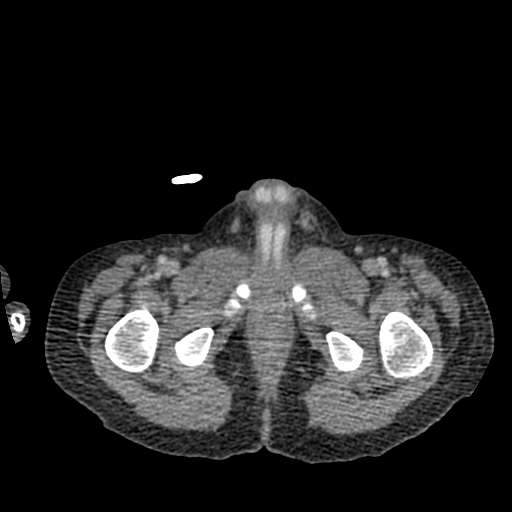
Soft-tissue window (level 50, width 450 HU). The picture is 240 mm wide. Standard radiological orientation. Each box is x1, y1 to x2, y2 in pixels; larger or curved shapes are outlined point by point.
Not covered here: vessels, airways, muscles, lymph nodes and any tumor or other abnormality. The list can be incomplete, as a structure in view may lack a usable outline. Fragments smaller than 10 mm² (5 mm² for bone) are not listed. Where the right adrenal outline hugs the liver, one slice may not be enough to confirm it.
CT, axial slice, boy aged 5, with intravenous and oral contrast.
Structures:
[{"structure": "right proximal femur", "location": ["outline [138, 309, 147, 311, 157, 322, 155, 349, 151, 362, 144, 370, 126, 371, 109, 358, 106, 352, 105, 341, 109, 331, 119, 320]"]},
{"structure": "left proximal femur", "location": ["outline [390, 312, 397, 312, 408, 317, 426, 334, 431, 343, 432, 352, 427, 361, 408, 375, 392, 375, 387, 370, 383, 360, 379, 328, 384, 318]"]},
{"structure": "other bones", "location": ["x1=175 y1=327 x2=213 y2=366", "x1=224 y1=297 x2=243 y2=317", "x1=236 y1=284 x2=249 y2=298", "x1=292 y1=285 x2=305 y2=302", "x1=302 y1=303 x2=317 y2=318", "x1=326 y1=331 x2=363 y2=371"]},
{"structure": "skin surface", "location": ["outline [262, 180, 280, 180, 300, 188, 353, 232, 400, 236, 439, 248, 457, 259, 476, 281, 492, 322, 493, 343, 489, 358, 473, 388, 422, 433, 378, 455, 329, 463, 301, 461, 265, 451, 224, 458, 171, 455, 115, 433, 53, 379, 45, 357, 45, 323, 58, 284, 76, 260, 114, 242, 194, 230, 241, 191]"]}]